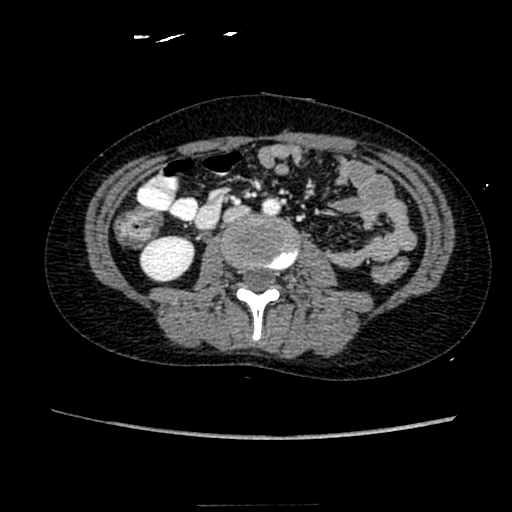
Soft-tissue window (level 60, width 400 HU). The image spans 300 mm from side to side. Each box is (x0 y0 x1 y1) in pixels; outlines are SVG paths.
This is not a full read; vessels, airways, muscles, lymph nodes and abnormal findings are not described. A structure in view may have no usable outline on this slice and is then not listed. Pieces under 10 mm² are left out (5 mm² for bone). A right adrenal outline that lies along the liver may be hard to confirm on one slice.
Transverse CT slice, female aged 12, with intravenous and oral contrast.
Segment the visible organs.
Large bowel: (113 207 162 247); (370 257 408 284)
Small bowel: outline M234 149L239 150L243 158L227 174L218 176L203 169H196L182 176L177 184L175 193L178 198L193 196L201 206L210 190L221 186H228L231 189L222 198L218 223L213 229H200L192 220L184 221L164 211L146 207L136 199L135 194L139 186L164 164L177 159L208 156Z; (257 143 309 176); outline M339 156L348 161L372 165L378 174L388 177L396 197L406 205L408 224L417 237L412 249L399 251L386 262L365 259L354 267L340 265L328 258L329 251L357 252L368 239L380 236L386 231L384 223L379 219L374 220L365 230L357 211L342 212L330 205L335 200L349 198L358 192L351 183L335 182Z
Right kidney: (140 236 194 281)
Bone: outline M241 288L248 290L256 295L262 294L267 290H276L278 292L277 298L269 301L264 306L261 318L260 336L257 339H255L253 336L254 317L252 310L245 301L238 297V291Z; (272 252 295 269)
Body surface (skin): outline M240 94L295 96L374 118L416 140L459 179L485 225L491 252V278L477 320L452 349L424 365L387 377L323 381L239 364L176 367L129 359L95 345L60 314L46 282L44 248L56 208L76 177L101 152L133 130L185 106Z